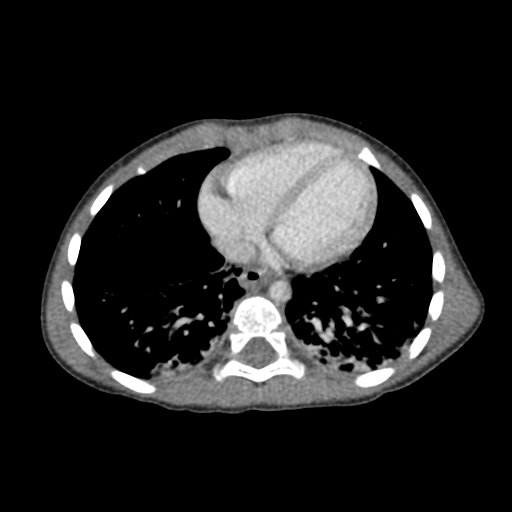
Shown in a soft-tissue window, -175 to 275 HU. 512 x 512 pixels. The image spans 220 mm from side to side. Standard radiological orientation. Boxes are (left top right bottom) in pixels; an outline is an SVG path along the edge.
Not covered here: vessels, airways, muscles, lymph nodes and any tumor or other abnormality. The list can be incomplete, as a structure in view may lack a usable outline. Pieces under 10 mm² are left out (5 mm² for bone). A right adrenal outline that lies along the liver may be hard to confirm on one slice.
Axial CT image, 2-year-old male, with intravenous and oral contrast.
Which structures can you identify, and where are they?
Spinal canal: (241 338 272 367)
Right lung: outline M213 148H225L229 153L203 178L196 198L197 216L210 245L223 258L218 270L225 274L222 282L235 280L242 293L221 314L225 328L211 337L208 345L197 355L183 360L175 353L158 361L142 375H132L107 361L96 350L80 323L73 281L82 238L113 193L129 180L174 156Z with a hole M178 306L181 315L201 312L204 318L170 334L163 325L175 317L173 310Z
Left lung: outline M374 170L390 180L406 197L421 221L431 249V296L423 322L414 320L411 324L414 333L395 345L391 353L373 358L359 342L353 341L354 352L334 354L330 345L339 340L338 336L350 340L349 329L355 334L367 331L375 344L380 346L383 343L373 329L383 326L371 322V311L359 304L352 308L340 303L336 307L344 326L340 333L336 328L335 313L329 312L324 321L315 309L306 311L300 318L310 328L309 337L304 338L298 336L293 328L301 319L289 321L286 307L294 298L292 281L295 278L303 276L308 279L334 265L348 262L372 229L378 210Z
Heart: outline M296 138L317 139L344 148L367 168L375 190V211L367 230L346 253L314 269L276 274L255 265L240 266L229 261L220 253L200 218L198 202L204 182L218 166L230 160Z
Esophagus: (238 267 265 293)
Bones: (61 281 73 310); (67 234 80 264); (70 323 93 355); (90 186 112 214); (112 371 154 393); (137 168 144 173); outline M257 296L269 301L278 312L280 322L271 331L284 334L283 340L287 358L301 365L303 374L299 378L286 373L275 374L261 381H255L242 375H227L219 380L215 374L219 373L232 360L260 369L275 362L279 357L278 352L266 338L259 335L252 336L239 351L235 353L232 351L230 336L241 331L233 321L236 310L244 300Z; (356 368 393 387); (358 148 379 167); (409 328 430 358); (412 194 431 227); (429 292 443 319); (432 252 445 281)
Skin surface: outline M284 113L314 114L349 124L383 143L410 167L441 214L480 292L482 315L471 336L444 361L412 383L370 401L348 406L233 413L182 411L103 391L66 371L51 354L43 336L42 293L60 236L93 183L132 149L176 126L203 119L251 118Z